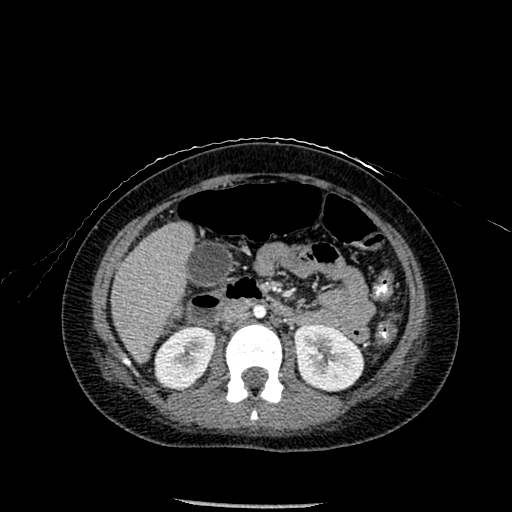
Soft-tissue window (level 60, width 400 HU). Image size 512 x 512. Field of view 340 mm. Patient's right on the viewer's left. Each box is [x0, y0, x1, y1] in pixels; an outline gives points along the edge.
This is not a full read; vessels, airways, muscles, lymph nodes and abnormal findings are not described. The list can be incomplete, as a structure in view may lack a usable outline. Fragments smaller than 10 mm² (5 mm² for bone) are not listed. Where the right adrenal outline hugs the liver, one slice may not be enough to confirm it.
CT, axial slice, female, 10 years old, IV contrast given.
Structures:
Liver: outline 175,222 185,222 193,230 193,243 181,265 184,290 147,360 141,363 126,346 114,322 112,289 118,270 129,254 149,235. Right kidney at outline 189,327 208,329 214,337 213,350 205,370 192,384 183,389 173,389 160,383 156,377 156,354 168,338 176,332. Large intestine at [172, 304, 184, 319]; outline 264,180 297,180 345,196 380,228 385,236 384,243 376,250 363,250 338,242 318,226 272,237 264,242 253,242 212,233 176,214 177,201 191,192; outline 385,270 391,270 393,272 394,290 388,301 384,303 377,303 371,297 371,290 377,276; outline 389,317 393,317 395,319 396,333 392,342 387,347 380,347 375,337 376,329 381,321. The gallbladder is at outline 205,242 217,242 222,244 231,256 231,267 228,274 220,283 212,286 199,285 193,282 187,277 184,271 184,262 190,250. The duodenum is at outline 245,275 253,277 265,293 290,308 293,313 288,317 283,317 276,314 266,305 256,301 229,301 222,307 220,318 213,325 197,324 187,318 186,309 188,302 194,295 219,288. The spinal canal is at outline 250,367 263,368 267,372 267,378 265,382 258,386 248,385 243,380 242,374 244,370. Small intestine at outline 307,240 320,240 333,245 349,266 362,273 368,298 377,308 368,325 370,335 363,343 356,342 327,323 297,324 293,321 299,311 314,308 316,296 334,287 337,283 334,280 317,272 300,277 279,266 275,268 275,274 268,277 255,271 254,260 262,245 282,242 292,246. Left kidney: outline 310,324 321,324 337,330 360,351 363,359 361,372 348,387 336,391 319,389 308,384 300,374 295,333 300,327. Bones at outline 249,325 263,326 272,331 279,340 281,361 277,378 282,389 277,402 268,401 262,397 261,393 268,379 268,372 258,365 247,367 241,373 240,377 247,392 246,396 236,402 230,402 226,398 230,381 226,350 234,334; [251, 411, 257, 419]. Skin surface at outline 268,139 312,144 358,163 395,192 421,221 447,264 457,295 459,336 449,373 436,396 414,418 390,433 356,445 326,451 277,453 239,447 166,447 146,441 113,423 91,403 68,361 62,339 61,312 64,287 74,255 102,213 124,192 157,170 207,148 243,140.